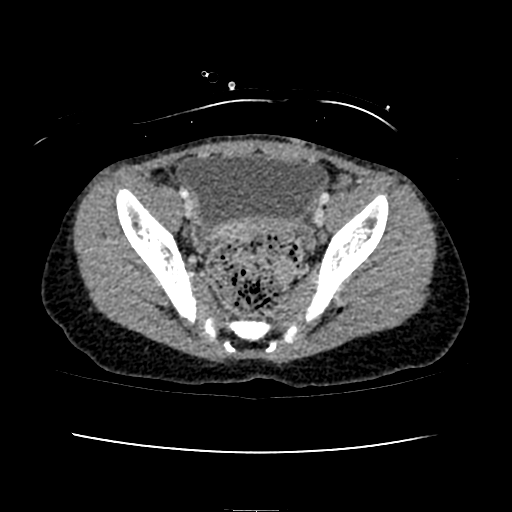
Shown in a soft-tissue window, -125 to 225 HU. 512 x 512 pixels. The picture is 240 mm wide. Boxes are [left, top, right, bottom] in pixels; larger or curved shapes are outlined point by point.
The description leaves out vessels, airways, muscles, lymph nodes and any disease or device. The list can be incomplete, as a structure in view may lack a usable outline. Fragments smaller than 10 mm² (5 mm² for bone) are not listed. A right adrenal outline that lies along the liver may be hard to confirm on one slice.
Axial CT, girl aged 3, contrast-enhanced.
Anatomy:
Bladder: outline 236,154 267,154 312,163 326,171 327,183 299,221 240,219 204,230 198,223 192,194 176,176 178,165 192,157; area 19.1 cm². Rectum: outline 264,225 294,232 303,247 303,263 277,311 266,317 244,317 229,310 219,300 207,274 206,260 211,250 224,239 242,230; area 15.0 cm². The uterus with cervix is at [217, 221, 255, 237]. Bone at outline 123,189 129,191 172,236 189,277 191,295 195,300 193,321 178,311 159,280 126,237 116,204 116,197; [205, 319, 214, 336]; [230, 321, 269, 339]; [285, 326, 296, 341]; outline 379,195 385,197 388,212 385,227 377,245 341,282 323,310 311,319 306,319 308,308 317,291 318,276 329,243 339,230. The body surface (skin) is at outline 248,133 300,138 382,164 406,176 423,193 455,245 469,292 463,327 440,358 429,365 379,379 331,387 295,388 266,380 180,385 106,371 67,338 44,305 42,273 64,215 88,182 104,168 126,158 200,138.